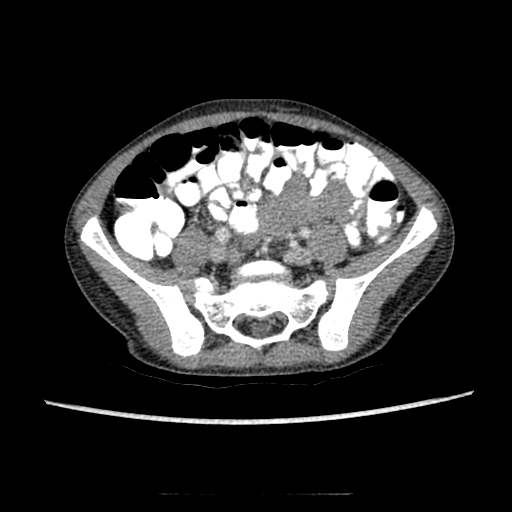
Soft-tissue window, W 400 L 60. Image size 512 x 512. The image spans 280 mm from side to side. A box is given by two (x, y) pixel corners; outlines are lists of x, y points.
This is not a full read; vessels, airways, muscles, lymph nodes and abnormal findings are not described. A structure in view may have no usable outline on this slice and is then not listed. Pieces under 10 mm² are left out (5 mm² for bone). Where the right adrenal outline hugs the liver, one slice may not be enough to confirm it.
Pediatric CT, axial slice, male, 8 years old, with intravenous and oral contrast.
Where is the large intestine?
Outline (248, 116) (262, 116) (314, 129) (321, 136) (313, 143) (278, 143) (253, 138) (242, 145) (218, 149) (179, 165) (164, 179) (165, 191) (183, 215) (183, 226) (173, 240) (170, 253) (144, 259) (125, 253) (114, 239) (110, 224) (114, 184) (123, 168) (150, 143) (166, 134) (196, 130); (366, 183)-(404, 243).
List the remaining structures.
Small intestine: outline (340, 137) (359, 144) (393, 176) (377, 182) (369, 190) (364, 205) (363, 237) (354, 248) (339, 224) (331, 219) (287, 233) (252, 235) (224, 225) (200, 202) (182, 203) (165, 186) (167, 177) (190, 160) (228, 152) (255, 141) (263, 141) (272, 147) (297, 147)
Bones: outline (93, 217) (97, 219) (113, 251) (131, 270) (149, 282) (158, 285) (176, 285) (179, 288) (189, 312) (203, 329) (203, 341) (195, 354) (183, 356) (174, 351) (168, 325) (153, 298) (134, 280) (82, 240) (80, 237) (82, 229); outline (200, 278) (206, 278) (213, 285) (211, 295) (223, 295) (243, 283) (268, 280) (283, 282) (298, 290) (322, 280) (325, 282) (327, 295) (309, 322) (293, 330) (286, 340) (266, 342) (256, 348) (236, 342) (208, 324) (202, 312) (194, 305) (194, 294) (199, 287) (195, 281) with a hole (278, 310) (289, 319) (287, 327) (278, 336) (262, 341) (255, 340) (239, 334) (231, 325) (231, 321) (240, 313) (263, 316); (240, 260)-(283, 275); outline (428, 210) (436, 223) (435, 229) (418, 244) (386, 264) (366, 286) (351, 317) (346, 346) (338, 350) (329, 350) (323, 347) (318, 333) (318, 325) (322, 316) (332, 305) (336, 292) (336, 280) (338, 278) (347, 279) (362, 276) (383, 263) (399, 248) (411, 228) (424, 217)
Skin surface: outline (228, 98) (288, 99) (330, 112) (403, 157) (432, 183) (444, 199) (453, 223) (453, 251) (449, 264) (437, 284) (388, 342) (366, 359) (342, 369) (302, 375) (198, 377) (170, 373) (137, 360) (78, 287) (66, 258) (64, 234) (70, 208) (86, 182) (117, 152) (170, 116) (202, 102)